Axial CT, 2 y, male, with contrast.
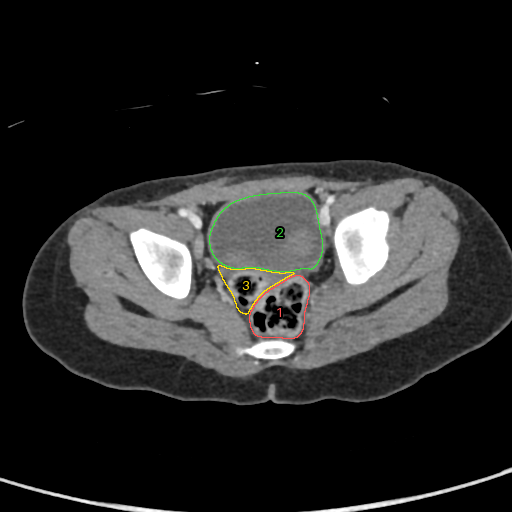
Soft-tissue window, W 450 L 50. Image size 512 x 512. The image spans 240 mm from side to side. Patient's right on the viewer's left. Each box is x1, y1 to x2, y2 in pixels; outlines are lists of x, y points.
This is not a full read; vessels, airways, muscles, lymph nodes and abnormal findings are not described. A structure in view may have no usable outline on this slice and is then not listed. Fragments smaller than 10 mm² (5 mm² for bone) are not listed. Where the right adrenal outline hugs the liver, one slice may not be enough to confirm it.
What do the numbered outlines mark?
1: rectum
2: bladder
3: large bowel
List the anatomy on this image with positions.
Large bowel: outline [218, 265, 231, 269, 255, 268, 272, 272, 294, 273, 265, 290, 254, 302, 248, 313, 245, 314, 240, 312, 236, 307, 234, 298, 218, 270]; area 3.9 cm²
Bladder: outline [280, 192, 302, 193, 313, 202, 322, 238, 322, 252, 317, 264, 311, 269, 275, 271, 258, 267, 233, 268, 219, 262, 209, 244, 210, 231, 219, 213, 236, 200]; area 16.7 cm²
Rectum: outline [294, 275, 302, 276, 309, 284, 309, 296, 301, 333, 294, 338, 255, 335, 249, 322, 249, 314, 254, 304, 269, 289]; area 6.3 cm²
Bone: outline [140, 229, 165, 236, 179, 242, 187, 249, 191, 259, 191, 277, 189, 290, 184, 297, 176, 298, 158, 289, 142, 269, 131, 240, 131, 235]; x1=247 y1=341 x2=292 y2=358; outline [368, 208, 384, 212, 387, 215, 388, 225, 385, 235, 387, 258, 383, 266, 365, 281, 351, 283, 347, 280, 340, 264, 334, 236, 339, 224, 346, 217]
Body surface (skin): outline [324, 160, 391, 162, 444, 178, 472, 195, 510, 238, 510, 328, 412, 385, 385, 397, 369, 401, 261, 402, 251, 405, 188, 401, 150, 391, 109, 387, 70, 371, 38, 347, 30, 336, 22, 310, 30, 267, 50, 235, 84, 206, 119, 188, 158, 178, 230, 166]